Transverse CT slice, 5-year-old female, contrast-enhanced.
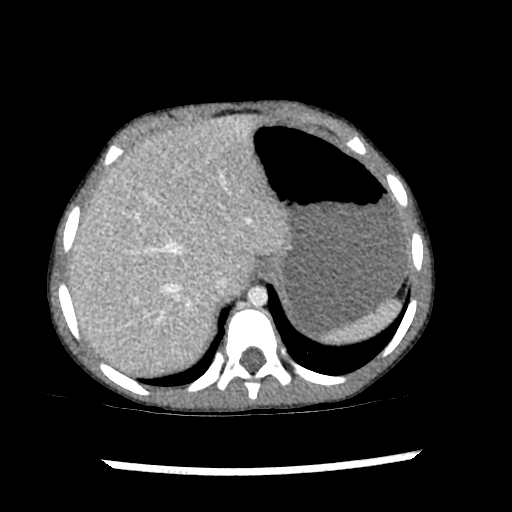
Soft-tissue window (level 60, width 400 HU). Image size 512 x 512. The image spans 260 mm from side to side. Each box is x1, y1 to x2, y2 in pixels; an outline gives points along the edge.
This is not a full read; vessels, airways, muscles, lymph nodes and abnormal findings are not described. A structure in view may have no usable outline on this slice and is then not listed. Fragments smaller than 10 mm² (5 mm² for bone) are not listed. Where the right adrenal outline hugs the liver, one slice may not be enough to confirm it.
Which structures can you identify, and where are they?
- Vertebral canal: outline [249, 347, 259, 349, 262, 352, 264, 358, 262, 364, 254, 370, 246, 369, 240, 364, 240, 358, 242, 354]
- Right lung: outline [224, 310, 227, 314, 222, 325, 221, 338, 215, 349, 209, 365, 202, 374, 196, 379, 180, 385, 154, 385, 148, 381, 155, 378, 162, 378, 178, 374, 195, 365, 204, 356, 217, 335, 220, 329, 219, 320]
- Left lung: outline [269, 287, 277, 295, 283, 313, 291, 326, 298, 333, 323, 346, 344, 347, 358, 344, 375, 337, 397, 319, 399, 322, 383, 348, 360, 367, 337, 375, 320, 373, 304, 367, 289, 353, 268, 306]
- Esophagus: x1=256 y1=256 x2=274 y2=274
- Liver: outline [235, 115, 257, 115, 267, 122, 251, 132, 250, 143, 263, 179, 283, 210, 287, 244, 277, 256, 260, 253, 253, 258, 248, 284, 241, 294, 226, 294, 227, 277, 220, 276, 215, 280, 213, 288, 219, 302, 213, 333, 207, 347, 192, 363, 178, 371, 157, 376, 127, 373, 91, 347, 78, 321, 68, 274, 80, 222, 104, 175, 129, 150, 177, 128]
- Spleen: outline [392, 298, 397, 298, 400, 301, 401, 308, 397, 315, 377, 333, 365, 339, 339, 344, 327, 343, 321, 339, 324, 335, 350, 324]
- Stomach: outline [277, 123, 309, 130, 371, 169, 387, 189, 409, 241, 407, 268, 396, 290, 359, 315, 320, 334, 308, 333, 298, 325, 280, 288, 279, 263, 290, 246, 290, 221, 268, 183, 253, 141, 257, 130]
- Bone: outline [61, 285, 64, 285, 67, 288, 70, 295, 77, 322, 77, 337, 72, 333, 69, 328, 61, 309, 58, 295]; outline [75, 207, 79, 209, 80, 214, 78, 226, 71, 246, 67, 250, 65, 250, 63, 244, 63, 231, 68, 216]; outline [102, 364, 105, 364, 127, 376, 142, 387, 147, 393, 135, 393, 112, 381, 102, 371, 100, 367]; x1=105 y1=146 x2=122 y2=164; outline [218, 353, 221, 354, 223, 361, 220, 366, 218, 377, 216, 380, 204, 388, 195, 391, 190, 391, 188, 388, 207, 371]; outline [245, 309, 257, 310, 269, 320, 276, 340, 275, 354, 290, 377, 286, 384, 283, 385, 270, 373, 256, 377, 266, 359, 260, 348, 251, 345, 242, 351, 239, 359, 239, 364, 250, 376, 248, 378, 234, 376, 223, 389, 218, 387, 218, 382, 229, 359, 226, 353, 229, 324, 237, 312]; x1=245 y1=382 x2=259 y2=399; outline [295, 364, 319, 374, 332, 377, 340, 377, 344, 380, 336, 384, 317, 384, 303, 378, 296, 371, 294, 365]; x1=347 y1=137 x2=365 y2=154; outline [413, 300, 416, 303, 416, 310, 411, 323, 399, 343, 389, 353, 384, 355, 383, 354, 393, 339, 409, 304]; x1=387 y1=174 x2=407 y2=205; x1=411 y1=233 x2=423 y2=269
- Body surface (skin): outline [267, 99, 298, 101, 341, 116, 365, 134, 403, 177, 421, 212, 433, 256, 433, 301, 427, 323, 415, 343, 392, 367, 360, 393, 342, 401, 225, 415, 172, 412, 130, 401, 85, 372, 66, 351, 54, 328, 48, 305, 47, 273, 62, 213, 108, 140, 134, 118, 178, 105]